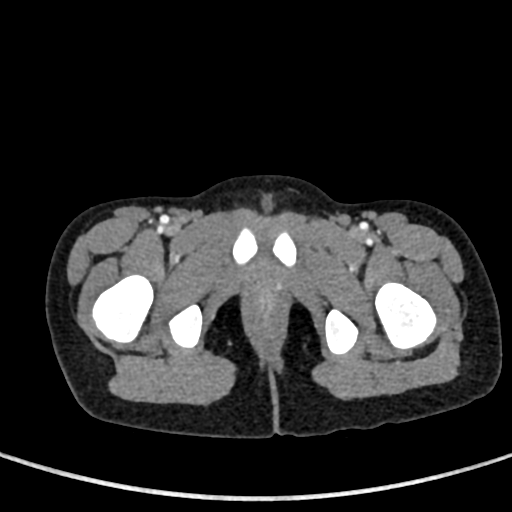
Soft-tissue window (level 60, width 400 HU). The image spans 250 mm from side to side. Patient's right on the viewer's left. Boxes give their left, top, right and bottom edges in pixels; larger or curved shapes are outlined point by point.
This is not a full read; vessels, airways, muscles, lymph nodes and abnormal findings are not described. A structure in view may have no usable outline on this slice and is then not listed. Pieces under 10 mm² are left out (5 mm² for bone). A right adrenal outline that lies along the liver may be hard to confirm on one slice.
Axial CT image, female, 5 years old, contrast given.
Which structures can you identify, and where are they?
Right proximal femur: outline (136, 275) (142, 276) (148, 281) (153, 296) (136, 335) (129, 341) (122, 342) (109, 337) (99, 329) (93, 316) (94, 306) (99, 296) (105, 291) (124, 278)
Rectum: left=258, top=286, right=274, bottom=325
Left proximal femur: outline (390, 283) (400, 284) (421, 297) (429, 305) (433, 313) (434, 323) (431, 330) (414, 345) (408, 347) (394, 345) (376, 308) (375, 299) (378, 292) (384, 285)
Other bones: left=169, top=305, right=201, bottom=347; left=233, top=228, right=257, bottom=263; left=273, top=232, right=296, bottom=266; left=325, top=309, right=357, bottom=354
Skin surface: outline (257, 174) (299, 178) (347, 202) (414, 200) (450, 216) (464, 230) (477, 251) (497, 301) (501, 323) (501, 367) (492, 388) (467, 405) (431, 417) (312, 437) (190, 437) (123, 427) (89, 414) (78, 403) (62, 374) (46, 319) (48, 269) (65, 228) (86, 209) (109, 200) (189, 195) (229, 178)